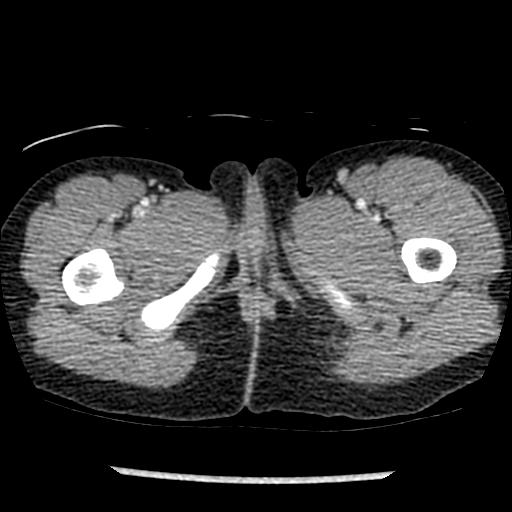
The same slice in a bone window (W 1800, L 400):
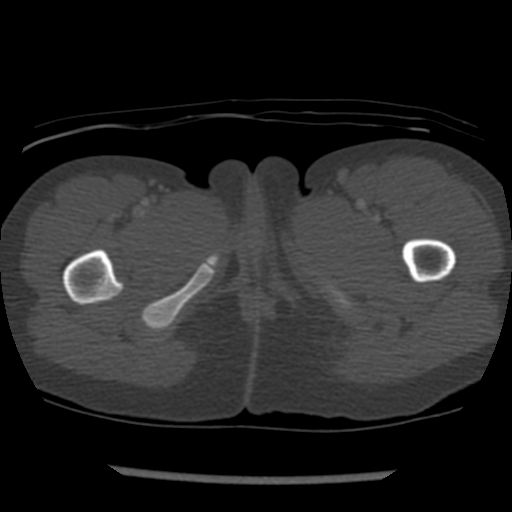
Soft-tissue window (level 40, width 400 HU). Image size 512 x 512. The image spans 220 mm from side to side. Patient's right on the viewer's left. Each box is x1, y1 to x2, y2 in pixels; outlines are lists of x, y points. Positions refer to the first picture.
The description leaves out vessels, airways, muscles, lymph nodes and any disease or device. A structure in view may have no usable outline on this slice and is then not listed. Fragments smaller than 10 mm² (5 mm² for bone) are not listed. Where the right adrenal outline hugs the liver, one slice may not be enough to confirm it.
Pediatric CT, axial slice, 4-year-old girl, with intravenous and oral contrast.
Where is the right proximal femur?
Outline [96, 249, 102, 249, 107, 254, 111, 261, 115, 278, 121, 283, 122, 288, 116, 295, 108, 299, 89, 303, 76, 302, 69, 297, 64, 287, 62, 279, 63, 272, 70, 262].
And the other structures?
- Other bones: outline [214, 254, 217, 256, 217, 262, 212, 267, 215, 271, 210, 280, 184, 304, 175, 316, 176, 318, 163, 328, 151, 328, 147, 326, 141, 317, 144, 308, 148, 304, 177, 291, 185, 285, 196, 272, 198, 266, 209, 256]; outline [422, 237, 444, 241, 453, 249, 456, 255, 456, 262, 451, 272, 440, 280, 416, 282, 410, 276, 407, 266, 403, 262, 401, 250, 404, 243, 409, 239]
- Skin surface: outline [399, 138, 436, 142, 473, 159, 494, 178, 510, 208, 511, 272, 507, 299, 510, 304, 487, 363, 465, 387, 426, 409, 386, 419, 246, 413, 206, 421, 170, 421, 84, 407, 46, 391, 31, 376, 1, 303, 4, 299, 0, 271, 1, 221, 30, 186, 47, 172, 82, 158, 130, 156, 165, 163, 192, 179, 201, 180, 227, 163, 250, 164, 276, 159, 305, 167, 344, 148]